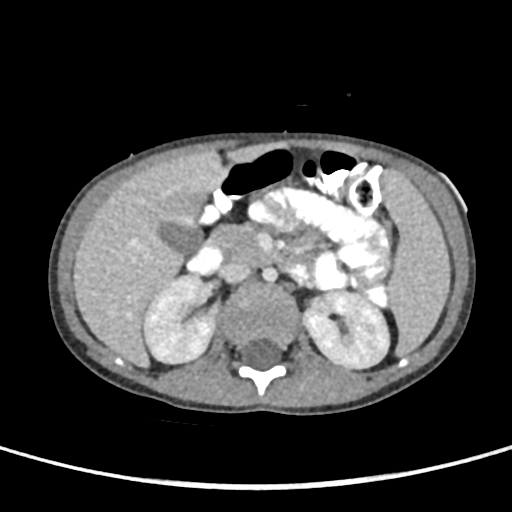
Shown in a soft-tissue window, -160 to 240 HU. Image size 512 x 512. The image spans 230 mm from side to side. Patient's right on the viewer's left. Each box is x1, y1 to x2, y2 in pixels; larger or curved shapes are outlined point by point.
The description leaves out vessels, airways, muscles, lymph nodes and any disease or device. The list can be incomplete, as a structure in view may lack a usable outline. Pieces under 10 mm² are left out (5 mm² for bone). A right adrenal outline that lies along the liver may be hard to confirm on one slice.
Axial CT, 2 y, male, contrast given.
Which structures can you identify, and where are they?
- Spinal canal: x1=242 y1=339 x2=280 y2=369
- Liver: outline [206, 150, 213, 150, 225, 169, 203, 201, 196, 218, 191, 221, 163, 216, 151, 225, 151, 232, 158, 243, 168, 252, 180, 256, 182, 262, 174, 275, 154, 293, 143, 313, 140, 334, 149, 360, 148, 366, 144, 367, 102, 341, 82, 315, 74, 282, 78, 246, 93, 216, 118, 187, 152, 166]; outline [269, 142, 282, 142, 284, 144, 270, 147, 249, 159, 241, 161, 232, 161, 227, 157, 227, 153, 230, 151]
- Gallbladder: x1=153 y1=218 x2=202 y2=255
- Spleen: outline [392, 168, 400, 171, 425, 200, 441, 230, 449, 259, 449, 284, 441, 311, 423, 340, 402, 356, 394, 353, 398, 344, 398, 327, 387, 293, 399, 232, 381, 187, 383, 171]
- Pancreas: outline [223, 224, 241, 225, 256, 229, 257, 233, 255, 240, 264, 250, 272, 251, 274, 253, 273, 260, 262, 266, 246, 265, 233, 260, 224, 244, 219, 239, 210, 238, 212, 232]
- Duodenum: x1=186 y1=240 x2=224 y2=274; x1=279 y1=258 x2=309 y2=282
- Small intestine: outline [279, 187, 313, 192, 385, 225, 392, 247, 386, 308, 357, 291, 316, 288, 310, 281, 310, 268, 294, 256, 295, 241, 252, 219, 248, 212, 251, 203]
- Large intestine: outline [277, 147, 289, 148, 294, 154, 294, 168, 288, 178, 235, 200, 231, 209, 214, 224, 201, 225, 197, 222, 201, 210, 212, 201, 212, 192, 219, 186, 231, 164, 246, 162]; outline [327, 148, 348, 152, 371, 166, 378, 164, 383, 167, 378, 176, 381, 201, 372, 214, 359, 212, 348, 202, 334, 199, 312, 187, 302, 178, 299, 171, 302, 161, 305, 158, 316, 158]
- Right kidney: outline [188, 274, 197, 274, 202, 279, 202, 285, 195, 303, 182, 320, 185, 322, 217, 300, 220, 301, 219, 310, 209, 341, 200, 355, 180, 363, 165, 363, 152, 354, 146, 343, 146, 313, 153, 298, 164, 286]
- Left kidney: outline [338, 290, 363, 296, 380, 310, 384, 318, 389, 345, 383, 357, 368, 367, 346, 367, 327, 358, 302, 322, 304, 311, 315, 297]
- Skeleton: outline [277, 365, 283, 366, 285, 369, 285, 373, 283, 375, 271, 379, 265, 387, 262, 394, 258, 392, 258, 387, 250, 377, 244, 377, 239, 373, 239, 369, 242, 366, 247, 366, 254, 370, 264, 372]
- Outer skin contour: outline [220, 132, 317, 132, 371, 140, 420, 158, 450, 180, 467, 212, 475, 255, 475, 285, 465, 328, 438, 366, 414, 384, 377, 403, 334, 414, 290, 416, 181, 409, 126, 391, 101, 378, 76, 358, 57, 330, 48, 289, 52, 243, 67, 208, 96, 175, 132, 154, 171, 140]